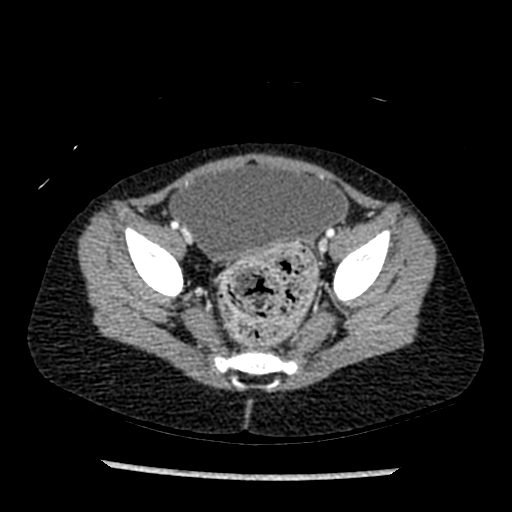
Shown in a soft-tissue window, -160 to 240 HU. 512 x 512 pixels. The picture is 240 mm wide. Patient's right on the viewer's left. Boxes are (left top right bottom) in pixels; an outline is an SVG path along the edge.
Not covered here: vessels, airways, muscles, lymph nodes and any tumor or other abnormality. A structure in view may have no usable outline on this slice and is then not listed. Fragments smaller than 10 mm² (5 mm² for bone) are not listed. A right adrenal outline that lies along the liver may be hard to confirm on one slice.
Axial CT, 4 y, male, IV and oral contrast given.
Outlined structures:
| Label | Position |
|---|---|
| Urinary bladder | outline M248 165L284 169L332 184L345 197L347 210L344 217L315 237L280 239L226 261L207 255L171 213L170 198L178 188L202 176Z |
| Rectum | outline M279 244L305 246L313 252L318 273L310 303L300 322L283 340L262 345L238 343L230 335L220 313V281L234 262L260 256Z |
| Skeleton | outline M127 228H130L163 248L174 258L182 276V287L177 294L169 296L155 290L149 286L138 273L128 249L125 233Z; (215 353 297 373); (233 380 243 388); (268 380 278 387); outline M386 230L389 233L387 250L381 269L373 282L358 296L348 300L340 299L334 290V278L338 266L350 253Z |
| Outer skin contour | outline M239 142H286L330 150L381 174L411 199L446 243L479 316L483 355L475 376L462 392L433 407L342 433L287 438L210 435L171 429L120 415L56 386L40 372L28 345V323L52 250L70 222L97 196L140 170L204 148Z |